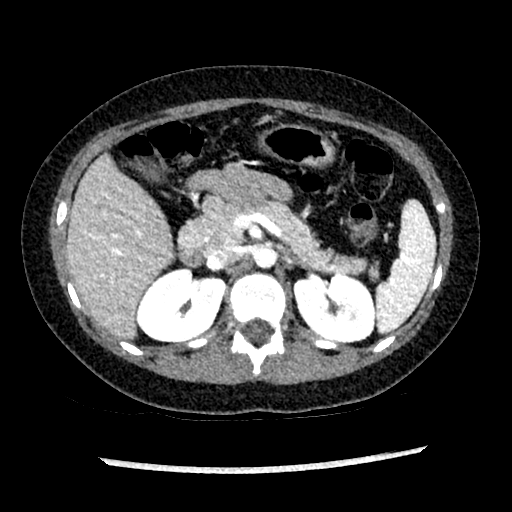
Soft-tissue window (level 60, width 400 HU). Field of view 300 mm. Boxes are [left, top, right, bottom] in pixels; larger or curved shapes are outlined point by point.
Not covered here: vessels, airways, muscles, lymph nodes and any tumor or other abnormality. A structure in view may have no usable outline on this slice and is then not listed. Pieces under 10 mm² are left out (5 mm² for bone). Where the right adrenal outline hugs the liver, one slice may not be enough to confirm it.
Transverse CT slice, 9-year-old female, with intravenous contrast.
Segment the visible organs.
- Spinal canal: [244, 318, 268, 341]
- Liver: outline 105,152 119,170 156,202 169,226 175,253 173,260 149,282 137,301 134,309 136,335 133,338 115,335 92,315 76,287 68,262 69,220 78,184 90,165; 44.1 cm²
- Gallbladder: [136, 159, 165, 183]; 1.7 cm²
- Spleen: outline 412,199 421,204 433,230 436,243 434,264 425,290 413,311 395,329 380,333 376,322 376,288 389,277 390,268 400,254 398,240 402,209 404,204; 16.2 cm²
- Stomach: outline 286,124 307,126 323,133 336,149 334,163 329,167 302,165 278,159 264,152 257,143 258,136 269,128; 8.9 cm²
- Pancreas: outline 210,195 238,207 270,200 283,202 309,226 321,246 330,246 341,255 361,256 370,262 374,257 379,258 379,279 371,282 366,273 325,273 304,266 296,259 271,220 258,212 243,213 232,220 243,235 237,246 223,248 207,256 200,244 178,248 179,229 201,213 202,201; 20.7 cm²
- Duodenum: [178, 246, 203, 267]; 1.5 cm²
- Small intestine: outline 230,162 238,162 248,168 281,178 291,187 293,198 289,201 267,198 242,206 227,201 211,191 201,189 191,192 184,186 186,178 194,172 201,169 219,169; [298, 172, 325, 194]; 12.2 cm²
- Large intestine: outline 171,119 181,119 199,126 205,135 201,155 197,159 193,159 186,167 175,172 169,172 154,157 144,156 129,160 120,153 118,147 122,138 128,134 143,132; outline 354,137 361,137 385,148 394,160 393,178 389,188 383,197 372,205 378,222 377,234 362,246 354,245 350,241 347,222 348,209 360,199 351,186 350,166 344,157 346,144; 22.9 cm²
- Right kidney: outline 184,268 191,271 194,280 216,277 223,281 223,295 215,318 205,331 184,341 163,341 150,337 137,321 140,302 147,289 157,279; 16.4 cm²
- Left kidney: outline 338,275 362,283 373,302 375,312 373,330 359,341 334,341 322,337 306,323 296,304 294,284 297,280 310,280 317,291 324,296 328,292 331,278; 14.1 cm²
- Bones: [56, 202, 67, 224]; [68, 283, 80, 307]; [120, 341, 141, 355]; [188, 338, 206, 347]; outline 253,274 266,275 274,279 280,285 285,297 284,310 279,320 284,350 282,353 268,354 260,364 260,371 257,374 253,372 254,365 246,353 231,350 236,331 253,347 259,349 270,341 276,330 267,320 260,317 256,316 241,322 234,316 230,301 232,288 239,279; [315, 339, 336, 348]; [373, 336, 394, 352]; [432, 266, 442, 289]; [436, 203, 444, 212]
- Skin surface: outline 239,64 316,68 349,76 377,88 407,107 439,137 456,158 471,188 479,222 479,256 465,308 447,336 422,363 394,386 364,401 331,409 285,414 197,415 151,407 115,389 84,365 50,329 30,291 21,246 24,206 36,173 58,142 93,110 131,87 183,70